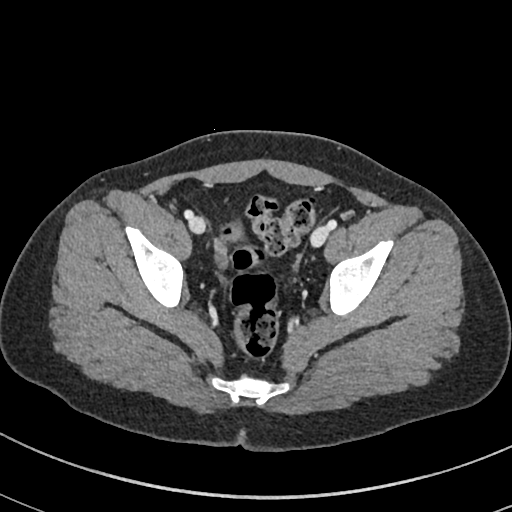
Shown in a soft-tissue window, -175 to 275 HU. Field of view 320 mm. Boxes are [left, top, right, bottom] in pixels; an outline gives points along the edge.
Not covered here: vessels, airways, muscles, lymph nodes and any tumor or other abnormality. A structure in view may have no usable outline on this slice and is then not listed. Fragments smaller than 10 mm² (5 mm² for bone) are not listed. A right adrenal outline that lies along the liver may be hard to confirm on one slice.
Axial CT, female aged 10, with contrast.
Outlined structures:
Large intestine at outline 254,193 280,202 280,209 272,214 275,217 280,217 292,200 314,195 317,198 316,221 298,246 257,264 277,279 275,303 261,309 234,308 229,300 230,281 235,271 229,255 234,248 231,243 222,242 217,231 224,222 240,218 248,241 255,247 264,245 255,236 243,212. Rectum: [233, 308, 279, 359]. Gonad (ovary) at [214, 252, 228, 270]. The bones are at outline 128,226 139,230 151,244 173,256 179,262 182,268 182,285 180,297 176,305 167,307 160,303 144,283 126,233; outline 214,378 217,378 224,382 234,382 243,378 264,381 272,385 268,392 269,393 274,392 277,389 281,389 282,388 280,386 283,384 287,384 288,388 287,390 281,393 269,397 262,404 258,404 256,402 256,400 258,399 257,397 250,397 246,395 239,395 238,400 234,402 231,396 226,391 218,389 214,386 212,383 212,380; outline 388,240 391,240 393,244 369,293 355,308 346,314 339,315 335,313 330,305 329,280 333,269 340,262 359,256 381,241. Skin surface: outline 229,130 298,132 334,140 423,186 445,203 487,256 510,306 510,364 484,398 465,409 362,441 267,455 237,447 163,441 108,425 77,411 54,394 26,380 1,358 1,288 41,222 81,184 104,170 146,158 198,136.